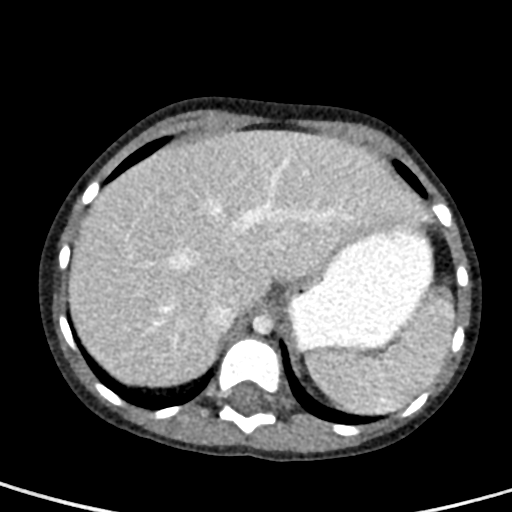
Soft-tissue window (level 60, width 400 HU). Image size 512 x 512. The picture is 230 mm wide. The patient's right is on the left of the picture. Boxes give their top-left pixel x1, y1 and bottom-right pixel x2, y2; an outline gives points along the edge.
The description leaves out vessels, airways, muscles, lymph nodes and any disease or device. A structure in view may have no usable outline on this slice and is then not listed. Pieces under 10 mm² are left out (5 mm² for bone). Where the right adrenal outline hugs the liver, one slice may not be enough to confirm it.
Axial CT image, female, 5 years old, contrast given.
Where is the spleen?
Outline [434, 285, 450, 289, 454, 319, 443, 364, 421, 392, 394, 411, 358, 413, 343, 408, 318, 387, 304, 361, 305, 352, 315, 348, 370, 352, 389, 348, 402, 336].
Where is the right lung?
Outline [156, 141, 163, 142, 148, 155, 136, 161, 115, 176, 112, 176, 114, 171, 129, 156, 146, 145]; outline [197, 388, 199, 388, 199, 390, 189, 399, 181, 403, 167, 405, 164, 407, 147, 407, 130, 400, 130, 398, 148, 401, 170, 400, 187, 394].
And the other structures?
- Liver: outline [230, 130, 303, 133, 357, 145, 379, 158, 432, 216, 423, 223, 394, 221, 370, 229, 338, 245, 317, 272, 286, 283, 272, 283, 228, 327, 217, 345, 205, 378, 193, 389, 163, 400, 127, 395, 106, 381, 88, 360, 72, 321, 70, 278, 80, 233, 97, 197, 167, 143, 181, 136]
- Stomach: outline [395, 223, 407, 223, 424, 230, 431, 243, 434, 261, 433, 277, 425, 296, 400, 336, 379, 350, 324, 345, 300, 351, 286, 314, 286, 290, 303, 278, 318, 274, 332, 253, 343, 244]
- Left lung: outline [398, 164, 406, 168, 416, 178, 421, 187, 421, 192, 416, 189, 398, 170]
- Bones: x1=59 y1=246 x2=69 y2=268; x1=60 y1=317 x2=73 y2=347; x1=82 y1=182 x2=98 y2=203; x1=96 y1=384 x2=121 y2=404; x1=156 y1=407 x2=178 y2=418; x1=220 y1=339 x2=278 y2=391; outline [226, 406, 228, 406, 235, 412, 246, 418, 258, 413, 262, 413, 271, 414, 275, 420, 273, 423, 260, 424, 247, 433, 232, 420, 222, 419, 220, 417, 220, 412]; x1=334 y1=425 x2=357 y2=435; x1=402 y1=393 x2=427 y2=415; x1=433 y1=204 x2=450 y2=226; x1=452 y1=327 x2=463 y2=351; x1=457 y1=266 x2=467 y2=285
- Skin surface: outline [206, 96, 329, 105, 374, 116, 407, 139, 455, 202, 473, 243, 481, 276, 482, 304, 477, 342, 467, 368, 447, 399, 403, 438, 362, 455, 323, 462, 284, 463, 251, 457, 204, 455, 169, 447, 108, 423, 81, 402, 62, 376, 46, 339, 38, 297, 42, 249, 60, 206, 90, 165, 138, 122, 175, 102]